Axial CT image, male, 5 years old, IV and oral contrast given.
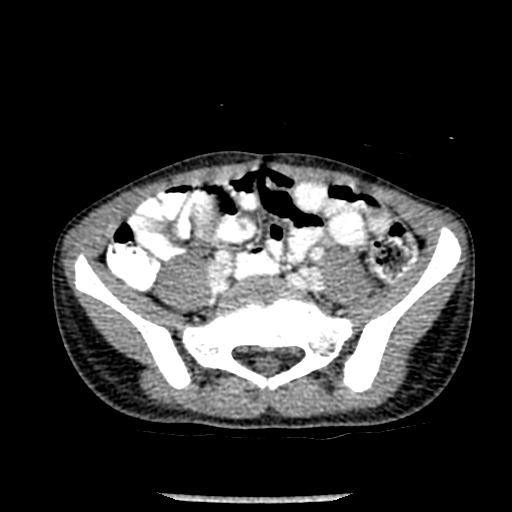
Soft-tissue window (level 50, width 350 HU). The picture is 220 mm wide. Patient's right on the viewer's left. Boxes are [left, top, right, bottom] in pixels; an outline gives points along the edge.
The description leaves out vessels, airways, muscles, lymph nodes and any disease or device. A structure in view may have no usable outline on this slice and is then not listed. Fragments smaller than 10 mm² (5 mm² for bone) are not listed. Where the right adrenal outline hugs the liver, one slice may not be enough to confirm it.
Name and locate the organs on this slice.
[{"structure": "small intestine", "location": ["outline 256,165 266,165 300,178 359,188 384,207 387,223 363,243 340,247 316,243 309,248 304,260 285,274 247,280 233,276 235,256 227,247 207,253 196,248 187,249 163,261 138,240 129,217 149,195 174,184 225,176"]},
{"structure": "large intestine", "location": ["outline 126,220 131,225 137,243 161,263 151,288 145,292 140,292 118,279 111,272 106,260 110,238 115,229", "outline 392,213 410,230 419,249 419,255 414,269 406,277 396,283 385,285 368,271 364,263 364,255 370,240 387,228"]},
{"structure": "skeleton", "location": ["outline 81,255 116,299 144,320 161,326 168,332 189,376 189,382 186,385 178,389 168,382 156,364 141,332 129,319 110,305 76,287 75,264", "outline 281,300 304,305 311,303 326,317 349,321 351,334 327,364 274,389 267,385 262,388 226,369 202,365 185,346 183,333 186,328 205,327 221,315 245,310 251,305 266,308 with a hole 243,344 296,345 306,355 286,372 266,380 232,358 231,350", "outline 442,228 448,229 457,240 460,248 458,261 399,317 389,333 378,370 370,386 361,391 353,391 344,382 344,369 345,363 356,350 363,329 370,321 397,305 416,285 431,261"]},
{"structure": "outer skin contour", "location": ["outline 216,151 306,153 330,158 440,203 460,216 470,232 474,248 473,314 461,360 434,400 408,417 375,426 230,430 136,419 109,406 87,386 66,352 54,310 52,262 60,234 80,211 117,188 180,160"]}]